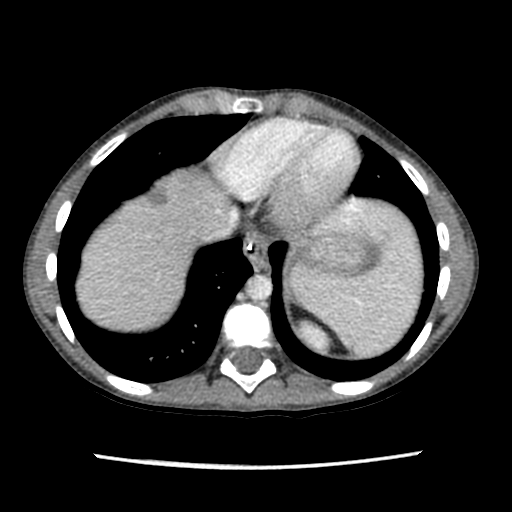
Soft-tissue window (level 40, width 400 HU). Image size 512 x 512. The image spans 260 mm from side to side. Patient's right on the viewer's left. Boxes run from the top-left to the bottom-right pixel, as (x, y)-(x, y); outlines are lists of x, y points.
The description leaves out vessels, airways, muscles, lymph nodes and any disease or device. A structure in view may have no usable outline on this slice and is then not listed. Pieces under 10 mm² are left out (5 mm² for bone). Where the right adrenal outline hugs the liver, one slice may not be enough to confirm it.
CT, axial slice, female aged 9, with intravenous and oral contrast.
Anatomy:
Right lung: outline (229, 114) (248, 117) (238, 130) (203, 158) (160, 175) (142, 192) (122, 200) (95, 226) (82, 246) (73, 291) (81, 314) (93, 325) (112, 333) (141, 335) (160, 329) (175, 315) (185, 296) (194, 258) (203, 247) (239, 239) (241, 252) (252, 273) (225, 310) (213, 349) (199, 366) (164, 381) (135, 381) (117, 375) (99, 364) (83, 347) (60, 298) (58, 249) (72, 207) (92, 171) (125, 140) (147, 125) (178, 116); about 52.9 cm² on this slice
Liver: outline (189, 168) (211, 177) (235, 208) (238, 222) (234, 231) (224, 237) (201, 241) (193, 247) (181, 296) (158, 323) (135, 330) (112, 329) (98, 324) (84, 312) (76, 291) (82, 258) (90, 239) (128, 202) (141, 198) (166, 178); outline (353, 198) (366, 198) (393, 206) (403, 214) (413, 231) (401, 232) (382, 244) (371, 243) (361, 236) (350, 233) (313, 235) (308, 232) (316, 221) (338, 205); about 47.9 cm² on this slice
Heart: outline (270, 115) (297, 116) (345, 128) (352, 133) (360, 153) (357, 170) (349, 186) (288, 238) (277, 237) (264, 212) (237, 199) (209, 168) (209, 156) (216, 148) (250, 122); about 31.7 cm² on this slice
Spinal canal: outline (241, 348) (252, 348) (256, 349) (259, 352) (260, 362) (256, 369) (252, 371) (242, 371) (236, 367) (233, 362) (233, 356) (234, 353)
Esophagus: outline (251, 233) (263, 236) (266, 241) (266, 257) (264, 267) (255, 267) (244, 253) (244, 238) (246, 235); about 1.7 cm² on this slice
Left lung: outline (360, 136) (370, 139) (392, 156) (421, 193) (435, 226) (439, 275) (429, 313) (404, 354) (369, 377) (336, 381) (317, 376) (294, 363) (276, 339) (270, 314) (274, 284) (268, 251) (275, 243) (285, 246) (281, 267) (283, 305) (293, 333) (311, 351) (336, 359) (370, 359) (387, 352) (402, 339) (414, 322) (424, 290) (421, 247) (414, 225) (397, 206) (354, 192) (352, 185) (362, 160) (358, 143); about 23.6 cm² on this slice
Spleen: outline (408, 234) (417, 245) (421, 264) (415, 308) (405, 329) (392, 344) (377, 353) (361, 356) (302, 304) (295, 293) (294, 280) (302, 268) (336, 276) (369, 272) (399, 237); about 22.6 cm² on this slice
Left kidney: outline (303, 321) (311, 322) (325, 332) (329, 339) (329, 347) (327, 350) (316, 350) (308, 345) (299, 336) (298, 328); about 1.7 cm² on this slice
Stomach: outline (330, 236) (352, 236) (359, 238) (364, 242) (368, 251) (368, 258) (361, 270) (356, 272) (336, 271) (316, 265) (307, 259) (306, 253) (313, 241) (317, 238); about 4.9 cm² on this slice
Skeleton: (46, 253)-(56, 280); (56, 201)-(70, 231); (56, 306)-(73, 341); outline (122, 134) (124, 134) (123, 139) (105, 157) (95, 164) (91, 163) (94, 156) (103, 146) (112, 139); outline (108, 376) (114, 376) (143, 384) (147, 386) (150, 391) (144, 394) (132, 394) (126, 392) (110, 383) (107, 378); outline (225, 359) (227, 359) (231, 363) (238, 373) (246, 376) (255, 374) (259, 370) (264, 361) (267, 359) (274, 365) (275, 371) (263, 378) (256, 384) (250, 392) (248, 392) (233, 378) (221, 371) (221, 365); outline (243, 304) (256, 306) (265, 314) (268, 321) (269, 332) (264, 340) (269, 345) (264, 345) (261, 347) (249, 344) (236, 346) (233, 345) (234, 341) (227, 337) (224, 325) (226, 316) (232, 308); outline (241, 98) (248, 98) (261, 102) (263, 104) (262, 111) (259, 113) (254, 113) (252, 111) (232, 111) (230, 107) (232, 104) (237, 99); outline (344, 382) (369, 382) (372, 385) (369, 389) (357, 394) (341, 394) (333, 390) (332, 387) (334, 384); (401, 160)-(427, 193); outline (428, 323) (431, 324) (431, 327) (426, 340) (422, 346) (411, 357) (407, 359) (414, 342) (426, 324); (437, 223)-(449, 249); (437, 266)-(450, 298)
Outer skin contour: outline (205, 86) (254, 90) (295, 88) (341, 100) (368, 115) (407, 145) (449, 190) (475, 239) (477, 280) (469, 304) (455, 328) (440, 347) (406, 378) (370, 397) (310, 410) (239, 412) (179, 409) (131, 401) (92, 384) (64, 360) (45, 336) (26, 300) (23, 261) (32, 229) (50, 194) (92, 144) (132, 113) (173, 92)